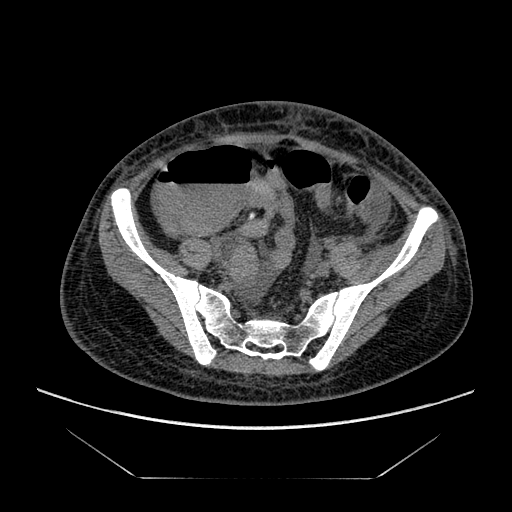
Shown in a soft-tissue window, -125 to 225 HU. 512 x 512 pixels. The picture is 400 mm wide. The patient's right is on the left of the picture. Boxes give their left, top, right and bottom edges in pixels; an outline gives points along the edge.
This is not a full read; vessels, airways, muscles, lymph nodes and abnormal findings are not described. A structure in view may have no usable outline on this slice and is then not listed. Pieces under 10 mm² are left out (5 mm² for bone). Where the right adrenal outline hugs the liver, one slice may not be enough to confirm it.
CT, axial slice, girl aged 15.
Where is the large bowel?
Outline (227, 141) (247, 144) (253, 154) (253, 182) (244, 208) (232, 222) (213, 233) (169, 237) (162, 230) (150, 204) (158, 173) (170, 159) (184, 150); left=277, top=147, right=332, bottom=215; left=345, top=173, right=371, bottom=215.
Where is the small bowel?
Outline (261, 154) (270, 157) (293, 200) (295, 247) (289, 264) (284, 269) (278, 270) (272, 263) (266, 262) (252, 281) (246, 285) (238, 285) (231, 280) (228, 271) (230, 258) (238, 243) (237, 229) (265, 213) (262, 207) (247, 205) (254, 187) (257, 160).
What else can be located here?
Bone: outline (121, 188) (129, 193) (135, 228) (148, 255) (167, 272) (223, 295) (229, 302) (231, 313) (240, 322) (267, 320) (295, 325) (307, 316) (319, 298) (379, 277) (398, 256) (423, 208) (431, 208) (437, 217) (426, 229) (409, 261) (366, 294) (322, 369) (317, 369) (310, 361) (330, 336) (330, 327) (322, 335) (309, 340) (297, 355) (290, 353) (278, 359) (264, 358) (226, 346) (206, 328) (206, 318) (198, 311) (197, 319) (215, 352) (208, 363) (201, 363) (196, 358) (171, 288) (127, 244) (119, 230) (112, 194) with a hole (249, 341) (261, 345) (279, 344) (282, 350) (275, 354) (259, 354) (244, 346)
Body surface (skin): outline (263, 100) (299, 102) (342, 114) (380, 135) (429, 179) (452, 209) (465, 243) (472, 301) (462, 332) (438, 357) (388, 383) (346, 397) (295, 405) (227, 405) (193, 401) (116, 375) (76, 344) (66, 328) (60, 307) (60, 284) (66, 257) (94, 193) (120, 160) (167, 127) (222, 106)